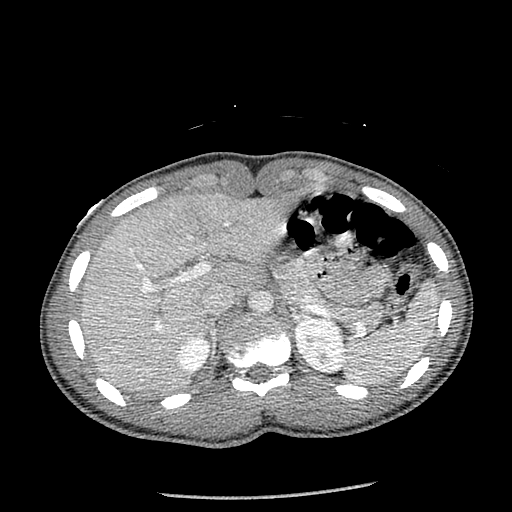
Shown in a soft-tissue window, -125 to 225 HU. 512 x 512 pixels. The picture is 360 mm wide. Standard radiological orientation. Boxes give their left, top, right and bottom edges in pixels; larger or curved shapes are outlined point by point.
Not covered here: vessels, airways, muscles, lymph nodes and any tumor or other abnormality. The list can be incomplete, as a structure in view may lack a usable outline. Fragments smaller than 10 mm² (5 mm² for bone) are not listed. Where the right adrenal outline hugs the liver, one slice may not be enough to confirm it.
Axial CT, male, 15 years old.
Outlined structures:
Liver: outline (298, 190) (301, 194) (287, 210) (273, 242) (266, 283) (242, 290) (227, 305) (207, 314) (199, 335) (185, 340) (177, 349) (175, 363) (178, 369) (192, 375) (184, 388) (163, 396) (145, 397) (124, 391) (103, 376) (86, 341) (81, 306) (90, 264) (117, 224) (152, 202) (179, 194) (215, 193) (255, 198)
Right kidney: left=177, top=338, right=209, bottom=371
Right adrenal: outline (210, 318) (214, 319) (216, 332) (216, 350) (212, 358) (211, 336) (209, 333) (206, 336) (204, 335) (207, 321)
Vertebral canal: left=247, top=365, right=270, bottom=381
Pancreas: left=274, top=262, right=325, bottom=304; left=337, top=308, right=380, bottom=332
Stomach: left=279, top=212, right=325, bottom=256
Left adrenal: left=290, top=308, right=306, bottom=321
Left kidney: left=295, top=317, right=343, bottom=374
Small bowel: outline (328, 246) (365, 254) (385, 270) (389, 280) (376, 309) (364, 305) (335, 304) (326, 296) (307, 270) (296, 263) (298, 260) (322, 253)
Large bowel: outline (324, 191) (346, 192) (379, 204) (399, 216) (417, 235) (424, 255) (423, 273) (415, 291) (396, 316) (385, 315) (382, 306) (392, 281) (388, 270) (365, 251) (333, 245) (318, 220) (303, 209) (302, 204) (308, 196)
Spleen: outline (429, 277) (436, 287) (437, 308) (431, 334) (420, 355) (404, 369) (381, 381) (357, 382) (347, 379) (343, 374) (347, 347) (400, 321)
Bone: left=68, top=321, right=83, bottom=357; outline (83, 252) (87, 252) (89, 254) (89, 261) (77, 285) (74, 289) (71, 289) (69, 284) (70, 271) (77, 257); outline (99, 379) (106, 381) (119, 392) (124, 401) (123, 405) (119, 405) (113, 402) (100, 392) (96, 384) (97, 380); outline (148, 188) (154, 188) (157, 193) (157, 195) (153, 199) (144, 202) (120, 215) (113, 214) (114, 209) (125, 199); left=162, top=394, right=189, bottom=408; outline (281, 335) (283, 335) (289, 341) (289, 356) (282, 363) (277, 365) (268, 365) (260, 361) (257, 361) (248, 367) (241, 367) (234, 363) (234, 360) (241, 359) (250, 349) (255, 349) (263, 340) (276, 340); outline (283, 373) (286, 373) (289, 377) (287, 382) (284, 385) (279, 385) (270, 388) (263, 395) (259, 395) (251, 390) (241, 391) (236, 389) (233, 385) (233, 381) (236, 378) (254, 384) (260, 384); left=336, top=384, right=366, bottom=399; outline (365, 188) (374, 188) (391, 195) (403, 205) (403, 210) (395, 211) (374, 201) (364, 192); outline (423, 358) (426, 358) (429, 361) (426, 370) (414, 382) (403, 387) (402, 384) (409, 370); left=428, top=243, right=447, bottom=270; left=438, top=300, right=451, bottom=334
Body surface (skin): outline (292, 150) (334, 156) (389, 178) (420, 200) (449, 231) (463, 260) (473, 297) (469, 338) (450, 375) (426, 400) (404, 415) (372, 429) (341, 437) (294, 437) (266, 433) (236, 447) (209, 449) (126, 435) (83, 413) (53, 380) (40, 344) (40, 312) (46, 289) (82, 218) (96, 203) (127, 182) (192, 156) (210, 152) (274, 154)